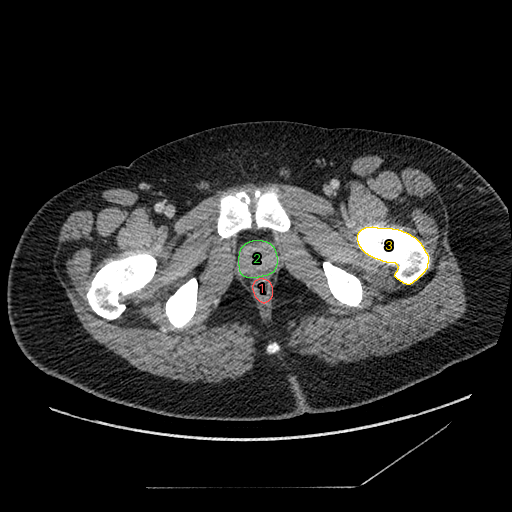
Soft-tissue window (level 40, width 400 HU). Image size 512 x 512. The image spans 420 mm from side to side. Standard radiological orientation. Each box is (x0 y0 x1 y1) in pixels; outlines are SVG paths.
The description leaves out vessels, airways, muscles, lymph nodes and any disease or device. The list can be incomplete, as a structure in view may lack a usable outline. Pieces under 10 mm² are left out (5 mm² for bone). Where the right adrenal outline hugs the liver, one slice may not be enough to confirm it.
Pediatric CT, axial slice, male, 16 years old, with intravenous and oral contrast.
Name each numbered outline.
1: rectum
2: prostate
3: left proximal femur
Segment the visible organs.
- Rectum: outline M259 278L268 280L272 286V296L268 301L264 303L259 301L255 297L252 289L254 281Z
- Prostate: outline M252 240L266 241L274 247L277 256V264L273 272L258 277H246L240 273L238 265L240 248L245 243Z
- Right proximal femur: outline M139 254H148L156 262L155 271L149 280L142 287L122 293L118 297V301L125 304V307L116 318L108 319L97 313L87 298V293L97 273L112 261H120L129 256Z
- Left proximal femur: outline M372 226L401 230L415 237L421 243L428 255V263L425 271L416 280L410 284L403 283L394 276L398 267L394 262H386L374 258L361 249L357 241V234L361 229Z
- Other bones: outline M192 279H194L197 283V298L195 304V311L191 318L184 325L177 327L169 320L166 314V303L183 285Z; outline M240 192H243L249 199L247 209L251 218V222L247 227L239 229L231 235L223 237L218 232V221L222 208V200L227 196H234Z; outline M257 193H272L275 196L289 220V226L286 230L279 231L268 226L258 225L255 218L258 206V198L256 194Z; outline M326 262L351 274L359 281L361 285V299L356 305H348L341 302L331 292L324 272V264Z
- Skin surface: outline M264 120L414 136L443 146L473 167L498 194L510 222V290L494 343L477 355L379 401L331 413H308L254 423H218L148 413L95 397L35 366L14 337L8 316L7 284L18 241L36 212L62 190L108 168L127 164L169 142L218 126Z